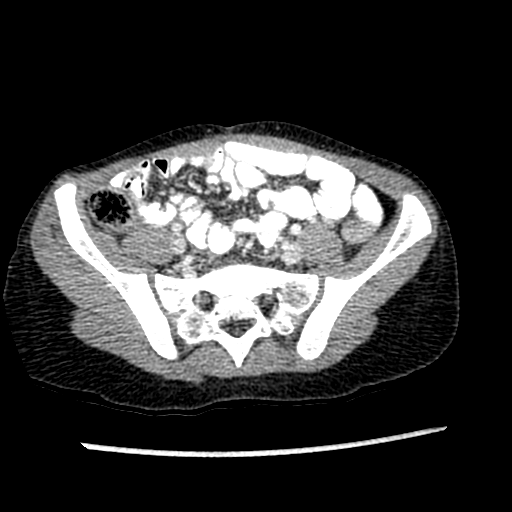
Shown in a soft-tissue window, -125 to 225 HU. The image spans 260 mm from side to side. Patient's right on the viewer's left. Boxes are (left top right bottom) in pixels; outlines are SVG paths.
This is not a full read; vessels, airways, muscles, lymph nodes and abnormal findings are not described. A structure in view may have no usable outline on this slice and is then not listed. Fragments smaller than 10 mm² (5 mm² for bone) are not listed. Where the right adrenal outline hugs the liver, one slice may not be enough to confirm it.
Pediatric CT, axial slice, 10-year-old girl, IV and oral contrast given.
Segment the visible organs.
Large intestine: outline M102 186L119 191L129 201L133 212V220L127 228L122 230L107 229L96 223L90 216L87 207L88 196L93 190Z; outline M349 219H355L367 225L372 230L371 235L366 240L360 243L351 244L345 241L341 236L340 228L342 224Z
Small intestine: outline M226 141L310 154L340 165L355 176L357 185L363 182L375 194L383 214L379 227L376 229L361 220L352 206L343 217L335 220L323 218L318 211L307 219L287 216V225L269 248L253 233H237L228 251L215 254L187 241L184 222L179 217L159 228L146 224L130 198L109 184L118 173L147 159L150 174L143 198L145 201L164 202L175 192L192 194L203 201L213 217L227 226L241 218H253L267 211L256 198L262 188L281 190L300 185L312 193L317 190L320 181L308 179L303 171L289 176L269 174L267 181L245 198L229 200L226 196L231 187L227 183L209 187L203 167L185 163L166 178L151 161L163 155L208 153Z
Skeleton: outline M65 184H72L75 188L79 218L97 249L122 273L143 276L158 303L156 284L160 278L181 280L189 275L199 278L229 266H256L288 274H310L316 278L313 301L302 312L286 315L292 325L290 331L283 333L273 328L268 334L257 337L238 365L215 339L188 342L178 332L181 313L162 307L175 348L174 357H165L150 344L117 289L66 238L55 197L56 191Z with a hole M201 289L218 297V303L209 313L200 311L192 302L193 295Z with a hole M261 293L271 294L280 303L270 320L253 302Z with a hole M231 315L252 317L256 322L242 336L234 338L218 326L221 319Z; outline M407 195L415 197L424 208L429 219L430 231L369 277L344 304L321 352L312 359L303 357L298 352V342L308 318L325 292L327 280L352 278L362 273L376 260L398 225L403 200Z
Outer skin contour: outline M253 121H282L315 130L407 168L428 187L447 220L458 270L459 318L446 350L418 371L341 397L298 402L243 400L176 411L126 407L86 393L55 387L33 376L14 338L2 300L1 285L20 227L45 185L68 168L97 160L169 130L194 124L226 125Z